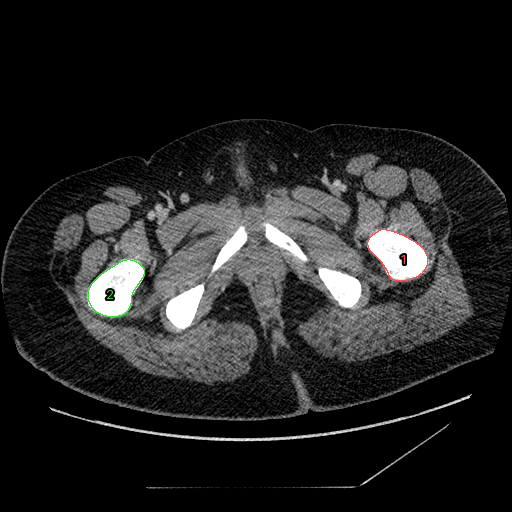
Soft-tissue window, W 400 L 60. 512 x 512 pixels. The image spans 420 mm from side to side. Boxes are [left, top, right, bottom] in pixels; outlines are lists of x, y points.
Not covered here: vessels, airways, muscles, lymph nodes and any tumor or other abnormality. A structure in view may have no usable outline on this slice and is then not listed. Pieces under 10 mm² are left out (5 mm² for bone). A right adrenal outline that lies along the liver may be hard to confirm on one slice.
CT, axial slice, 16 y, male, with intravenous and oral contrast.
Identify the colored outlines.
1: left proximal femur
2: right proximal femur
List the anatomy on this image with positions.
[{"structure": "right proximal femur", "location": ["[88, 259, 144, 316]"]},
{"structure": "left proximal femur", "location": ["[367, 229, 428, 280]"]},
{"structure": "other bones", "location": ["[166, 285, 203, 328]", "outline 241,227 245,231 244,242 221,265 215,267 214,265 221,249", "outline 267,224 273,226 288,236 299,247 304,258 301,259 289,250 272,242 266,236", "[319, 268, 361, 307]"]},
{"structure": "skin surface", "location": ["outline 245,118 278,120 303,128 357,124 416,130 449,142 482,167 503,195 511,239 510,290 490,352 378,401 337,411 252,423 176,419 124,409 78,393 29,363 20,353 12,332 1,291 0,272 2,252 28,206 63,178 119,158 146,157 201,128"]}]